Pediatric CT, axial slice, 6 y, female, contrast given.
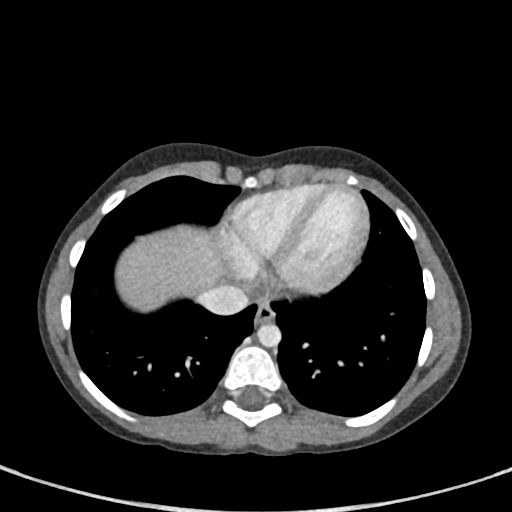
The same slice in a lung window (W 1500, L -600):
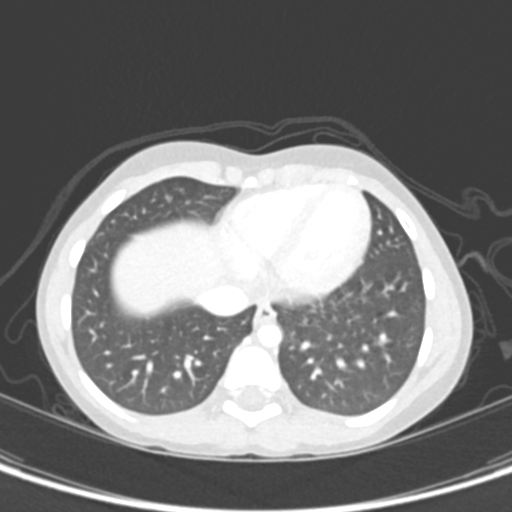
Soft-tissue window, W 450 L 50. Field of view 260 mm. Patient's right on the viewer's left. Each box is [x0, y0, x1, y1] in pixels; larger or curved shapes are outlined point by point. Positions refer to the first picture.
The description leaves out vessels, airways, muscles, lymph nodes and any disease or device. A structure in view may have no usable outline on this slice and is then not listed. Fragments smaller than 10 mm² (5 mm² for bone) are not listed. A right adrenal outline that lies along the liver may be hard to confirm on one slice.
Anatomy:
[{"structure": "right lung", "location": ["outline 173,176 234,186 238,192 210,223 183,220 134,235 118,252 113,263 112,287 117,301 130,314 145,317 181,302 198,305 217,316 232,316 250,306 255,307 255,313 251,332 234,348 223,374 202,402 183,411 148,415 113,401 83,369 72,339 72,290 76,268 86,244 104,217 146,186"]},
{"structure": "liver", "location": ["outline 177,226 190,226 207,232 222,254 227,274 222,281 196,297 179,295 150,311 138,310 125,302 118,292 115,280 118,261 134,241"]},
{"structure": "heart", "location": ["outline 314,183 351,186 365,201 369,213 367,240 352,270 336,286 322,293 299,292 228,277 228,265 210,231 230,207 260,192"]},
{"structure": "vertebral canal", "location": ["[237, 386, 265, 411]"]},
{"structure": "esophagus", "location": ["[255, 302, 274, 325]"]},
{"structure": "left lung", "location": ["outline 365,191 393,213 411,241 421,271 425,315 417,356 402,385 380,405 357,415 342,415 306,405 290,389 278,362 284,332 276,318 278,313 274,305 320,303 362,264 372,229 370,208 363,195 with a hole 316,367 322,372 312,380 309,376"]},
{"structure": "bone", "location": ["[60, 295, 70, 328]", "[69, 241, 84, 266]", "outline 80,372 83,373 111,402 133,420 121,417 101,404 83,384 80,377", "[102, 190, 125, 213]", "outline 227,401 233,402 238,408 248,412 262,410 270,404 276,404 281,409 281,411 278,414 259,421 253,426 249,426 239,418 233,416 223,409 223,406", "[225, 347, 280, 390]", "outline 391,400 394,400 395,402 389,411 373,423 363,426 350,426 346,423 347,420 363,416", "[396, 209, 416, 238]", "[418, 328, 432, 365]", "[423, 269, 434, 298]"]},
{"structure": "body surface (skin)", "location": ["outline 181,142 209,144 257,155 303,146 334,146 367,156 390,173 414,198 437,231 467,298 471,321 469,348 461,372 448,393 427,413 390,437 360,449 326,455 181,455 158,447 128,443 87,415 56,375 40,336 38,293 46,263 67,223 116,169 145,150"]}]